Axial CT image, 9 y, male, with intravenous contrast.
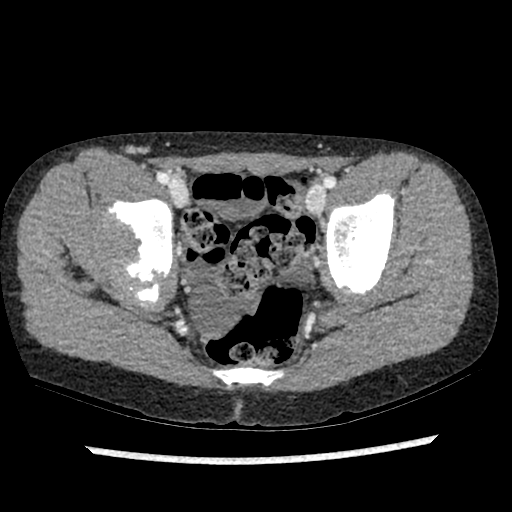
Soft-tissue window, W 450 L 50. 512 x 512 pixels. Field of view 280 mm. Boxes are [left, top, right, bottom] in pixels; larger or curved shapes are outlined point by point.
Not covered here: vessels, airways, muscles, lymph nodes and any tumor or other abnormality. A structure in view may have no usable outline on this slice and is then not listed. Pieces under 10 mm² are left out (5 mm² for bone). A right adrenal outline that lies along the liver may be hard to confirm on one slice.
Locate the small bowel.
Outline 203,171 239,172 259,176 265,190 266,203 264,208 248,219 230,221 212,208 193,202 190,194 190,183 193,176.
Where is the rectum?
Outline 267,282 295,284 305,293 300,338 292,360 276,368 252,365 219,367 209,362 203,352 204,340 228,329 253,307.
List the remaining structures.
Large bowel: outline 304,174 309,175 309,184 301,208 313,217 317,229 310,286 268,280 261,284 251,299 228,299 218,290 207,267 183,261 178,221 182,208 203,206 219,215 229,226 241,226 261,214 267,206 264,176 292,178
Bone: outline 144,200 159,200 168,207 171,213 171,266 166,273 154,271 152,278 145,281 131,276 127,270 130,264 139,259 138,248 141,241 128,224 118,219 110,211 110,208 117,201 140,202; [137, 285, 157, 301]; outline 234,368 256,368 270,372 280,372 281,375 266,385 261,382 241,383 235,381 231,383 226,383 216,374 216,371 229,370; outline 378,194 387,194 393,200 393,224 387,259 377,282 364,292 357,293 346,286 338,286 330,273 326,248 327,226 334,209 363,204
Body surface (skin): outline 176,131 287,132 379,138 421,148 450,164 467,181 479,201 494,253 498,309 493,333 482,354 463,371 404,399 297,427 166,421 35,377 22,358 1,298 1,213 12,188 34,161 61,146 115,134